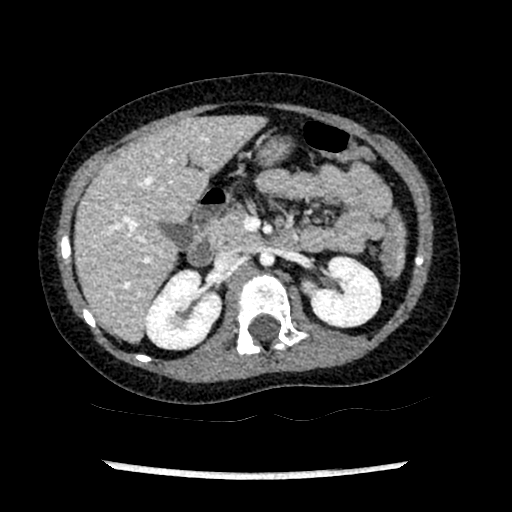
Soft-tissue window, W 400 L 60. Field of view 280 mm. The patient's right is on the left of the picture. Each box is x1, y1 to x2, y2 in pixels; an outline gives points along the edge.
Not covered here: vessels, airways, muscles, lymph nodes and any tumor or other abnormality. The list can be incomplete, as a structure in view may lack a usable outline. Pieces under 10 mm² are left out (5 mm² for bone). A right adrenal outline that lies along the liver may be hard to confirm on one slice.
Axial CT image, 4 y, boy, with intravenous contrast.
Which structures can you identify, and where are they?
- Spinal canal: x1=249 y1=314 x2=279 y2=340
- Liver: outline [216, 115, 256, 115, 268, 119, 216, 173, 208, 177, 185, 219, 162, 217, 153, 223, 153, 227, 178, 252, 145, 310, 141, 337, 136, 342, 129, 342, 97, 318, 84, 295, 74, 251, 78, 203, 106, 160, 119, 147, 186, 118]
- Gallbladder: outline [161, 219, 172, 220, 193, 226, 194, 229, 191, 237, 191, 242, 186, 249, 184, 250, 178, 247, 155, 227, 155, 223]
- Spleen: x1=396 y1=222 x2=404 y2=271
- Stomach: x1=192 y1=185 x2=229 y2=232; x1=255 y1=134 x2=297 y2=168
- Pancreas: x1=213 y1=208 x2=258 y2=250
- Duodenum: x1=187 y1=232 x2=214 y2=267; x1=270 y1=234 x2=300 y2=250
- Small intestine: outline [356, 160, 375, 170, 393, 197, 385, 217, 382, 238, 368, 240, 358, 253, 331, 249, 310, 252, 301, 245, 300, 235, 306, 226, 331, 226, 336, 222, 342, 209, 339, 200, 325, 195, 316, 200, 265, 196, 258, 192, 254, 182, 259, 172, 271, 168, 291, 173, 315, 173, 323, 163, 331, 162, 347, 172]
- Large intestine: x1=274 y1=117 x2=287 y2=129; outline [308, 119, 345, 128, 350, 132, 358, 144, 365, 144, 368, 146, 377, 159, 375, 161, 353, 159, 341, 163, 324, 157, 302, 141, 301, 126, 303, 121]; x1=379 y1=207 x2=401 y2=280
- Right kidney: outline [186, 268, 199, 273, 200, 284, 188, 306, 176, 314, 187, 320, 199, 299, 209, 290, 220, 297, 221, 312, 198, 344, 181, 350, 162, 348, 154, 344, 145, 332, 146, 313, 167, 282]
- Left kidney: outline [336, 256, 352, 258, 367, 267, 375, 275, 380, 289, 379, 308, 372, 317, 359, 325, 340, 327, 322, 320, 312, 309, 310, 298, 299, 288, 300, 279, 306, 276, 314, 280, 322, 289, 336, 290, 345, 294, 348, 290, 347, 284, 334, 277, 328, 270, 330, 260]
- Bones: x1=61 y1=236 x2=70 y2=258; x1=83 y1=309 x2=95 y2=326; x1=136 y1=355 x2=150 y2=362; outline [264, 275, 273, 277, 281, 284, 285, 290, 292, 325, 298, 332, 303, 332, 306, 335, 291, 345, 285, 344, 279, 349, 275, 346, 282, 342, 278, 337, 281, 327, 280, 321, 270, 313, 260, 312, 250, 320, 247, 326, 252, 343, 259, 348, 259, 351, 241, 354, 237, 350, 240, 327, 238, 316, 241, 309, 240, 295, 245, 284, 255, 277]
- Skin surface: outline [258, 72, 299, 74, 349, 88, 386, 109, 414, 136, 437, 170, 453, 210, 460, 257, 455, 303, 441, 331, 417, 357, 376, 381, 345, 387, 279, 387, 198, 405, 143, 397, 116, 385, 90, 366, 63, 338, 51, 317, 38, 263, 40, 224, 50, 189, 79, 139, 96, 122, 120, 106, 146, 94, 187, 82]